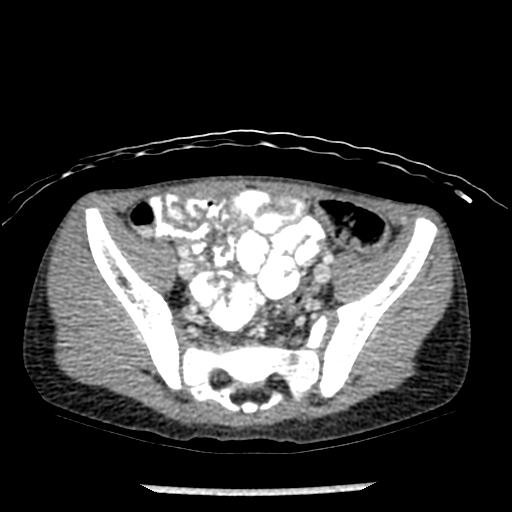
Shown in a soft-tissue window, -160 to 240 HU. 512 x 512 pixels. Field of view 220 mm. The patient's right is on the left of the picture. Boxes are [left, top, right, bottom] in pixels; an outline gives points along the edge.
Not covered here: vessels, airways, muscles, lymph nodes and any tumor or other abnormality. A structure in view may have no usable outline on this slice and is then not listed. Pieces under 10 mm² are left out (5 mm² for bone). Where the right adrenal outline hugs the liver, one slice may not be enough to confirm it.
Axial CT, 5 y, male, IV and oral contrast given.
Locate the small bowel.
Outline 243,189 265,189 300,196 325,233 328,244 288,297 271,300 242,328 231,331 207,317 187,286 189,281 212,268 212,255 207,250 195,252 188,238 157,236 159,218 148,197 169,192 232,192.
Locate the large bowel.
Outline 144,199 150,202 156,217 156,230 152,235 148,237 140,234 133,229 127,220 127,213 130,206 133,203; outline 316,195 344,196 366,204 383,214 390,222 394,235 389,250 381,256 370,256 332,238 314,210 313,204.
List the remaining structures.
Bone: outline 90,208 97,209 111,239 127,263 162,297 170,311 170,322 178,345 181,386 177,389 170,387 158,371 137,326 96,265 86,226 86,210; outline 261,346 293,353 312,350 319,365 317,379 297,398 290,389 289,381 277,371 262,380 248,383 236,379 221,367 212,368 207,373 208,385 216,392 230,389 228,397 238,408 236,410 228,409 214,399 197,399 190,389 192,386 184,381 183,357 189,348 219,354; [242, 402, 257, 412]; [261, 394, 281, 409]; [307, 316, 326, 348]; outline 419,218 429,220 436,228 419,271 380,316 356,356 343,385 332,395 323,395 320,382 324,353 339,322 337,310 372,292 388,276 408,247
Body surface (skin): outline 224,174 306,179 365,195 417,203 434,210 447,225 455,244 469,309 469,362 463,382 453,397 432,411 393,425 311,444 174,440 82,417 49,401 35,384 25,362 24,323 40,261 69,208 85,194 99,189 130,188 170,179